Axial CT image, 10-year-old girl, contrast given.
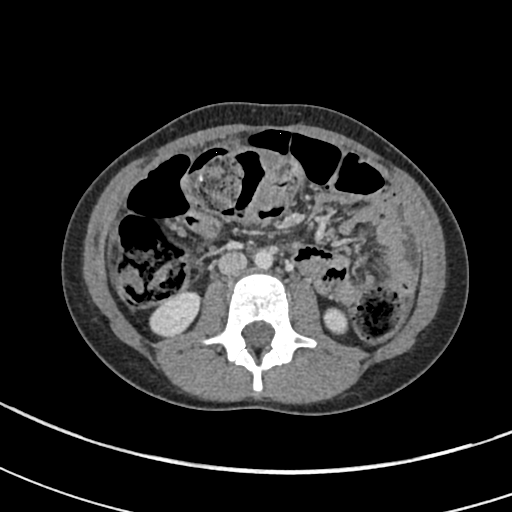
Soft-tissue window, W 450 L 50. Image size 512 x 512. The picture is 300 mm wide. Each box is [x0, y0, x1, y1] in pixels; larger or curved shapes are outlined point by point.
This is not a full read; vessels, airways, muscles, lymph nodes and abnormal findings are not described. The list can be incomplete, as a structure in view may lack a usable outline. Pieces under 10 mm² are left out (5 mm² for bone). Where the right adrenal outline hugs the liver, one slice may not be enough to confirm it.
Outlined structures:
| Label | Position |
|---|---|
| Small bowel | outline 208,217 212,217 222,222 223,229 215,239 205,241 196,234 195,231; outline 295,242 314,244 348,257 351,260 349,266 350,281 355,286 361,285 364,282 363,273 366,270 372,275 373,283 364,288 349,307 322,295 316,290 312,280 301,274 290,262 288,251 291,244; outline 387,185 393,187 406,204 421,246 420,272 411,307 405,293 386,280 385,263 373,225 369,221 362,222 348,236 339,231 341,223 363,207 365,201 328,205 324,211 312,215 314,194 317,192 368,197; area 28.9 cm² |
| Large bowel | outline 265,128 295,130 348,148 376,166 386,183 370,195 337,193 305,183 295,205 272,223 241,225 212,214 192,230 177,221 169,221 167,227 185,238 192,247 189,287 145,309 135,310 125,305 115,289 112,274 117,256 116,220 130,186 175,152; outline 380,283 391,284 402,293 406,302 406,316 399,329 389,338 377,343 366,343 358,337 352,327 352,312 360,295 367,288; area 87.4 cm² |
| Right kidney | outline 185,292 195,292 201,300 197,314 192,322 183,331 174,336 163,337 155,334 149,325 151,314 165,301; area 5.6 cm² |
| Left kidney | outline 332,306 343,311 347,318 348,330 343,334 336,335 330,332 325,327 322,321 322,312 324,309; area 2.1 cm² |
| Bone | outline 253,274 274,277 282,284 291,328 300,336 316,343 313,347 299,346 292,352 288,362 263,369 262,388 259,391 253,388 253,373 245,366 231,361 222,343 204,342 225,330 235,285 242,278 with a hole 255,319 269,322 275,330 272,349 264,356 260,366 254,363 240,335 242,328 |
| Body surface (skin) | outline 223,102 306,104 345,114 402,152 430,180 450,208 467,253 469,284 465,309 442,353 421,375 400,390 368,405 326,415 297,415 261,409 191,409 158,399 129,384 112,371 82,337 66,304 61,270 64,237 80,198 100,173 133,145 187,112 |